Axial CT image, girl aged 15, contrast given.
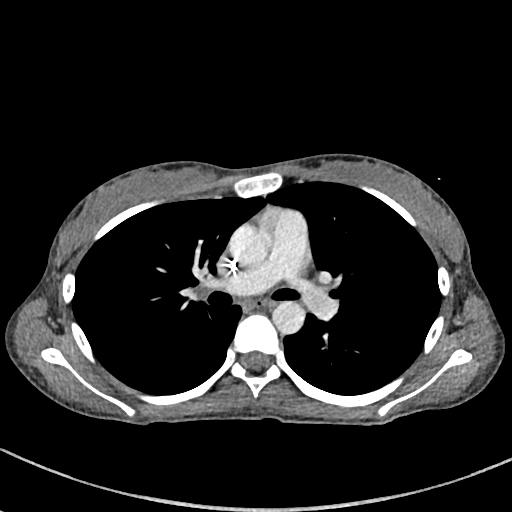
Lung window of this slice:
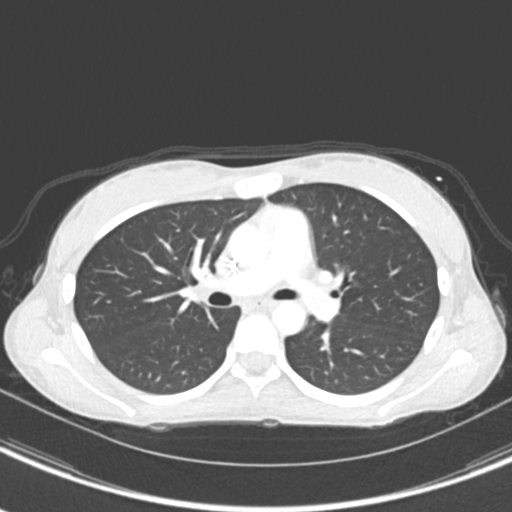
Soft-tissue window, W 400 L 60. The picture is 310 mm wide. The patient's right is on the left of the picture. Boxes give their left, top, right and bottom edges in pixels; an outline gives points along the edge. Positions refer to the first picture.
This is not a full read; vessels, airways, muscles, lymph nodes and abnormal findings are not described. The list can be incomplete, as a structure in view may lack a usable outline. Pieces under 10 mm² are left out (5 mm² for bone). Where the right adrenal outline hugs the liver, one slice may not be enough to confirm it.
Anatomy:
Right breast at outline (187, 165) (208, 168) (214, 171) (217, 177) (206, 183) (124, 203) (105, 217) (63, 260) (56, 261) (58, 232) (79, 212) (94, 191) (139, 171) (169, 170). Right lung: outline (223, 198) (261, 198) (263, 204) (231, 232) (212, 271) (208, 266) (209, 254) (200, 265) (204, 239) (199, 237) (189, 267) (196, 283) (174, 293) (184, 299) (179, 307) (181, 312) (191, 302) (210, 306) (208, 297) (214, 292) (229, 295) (230, 305) (240, 308) (241, 314) (225, 350) (225, 358) (204, 381) (190, 389) (162, 394) (137, 389) (119, 379) (98, 360) (76, 319) (72, 301) (78, 267) (103, 236) (145, 210) (174, 202). Heart: outline (269, 209) (290, 210) (302, 216) (309, 265) (302, 273) (255, 294) (235, 293) (224, 283) (219, 263) (234, 233). Spinal canal at left=243, top=352, right=268, bottom=371. Esophagus: left=251, top=296, right=277, bottom=308. Left lung: outline (308, 182) (351, 186) (380, 200) (421, 237) (437, 267) (439, 309) (420, 351) (397, 376) (364, 393) (342, 395) (321, 389) (300, 376) (289, 365) (284, 353) (284, 339) (301, 330) (308, 315) (329, 322) (340, 308) (340, 299) (333, 297) (331, 292) (338, 289) (344, 274) (340, 271) (333, 275) (316, 266) (308, 220) (299, 209) (278, 202) (280, 190) with a hole (325, 331) (329, 334) (328, 349) (322, 350) (321, 335). Left breast at outline (337, 158) (384, 162) (408, 172) (422, 182) (441, 200) (459, 224) (465, 244) (462, 260) (458, 263) (452, 262) (443, 253) (419, 215) (389, 189) (355, 175) (321, 171) (315, 167) (322, 161). The skeleton is at outline (48, 348) (57, 349) (77, 374) (93, 388) (107, 396) (110, 396) (120, 401) (131, 408) (134, 412) (131, 415) (129, 415) (117, 404) (97, 394) (82, 383) (65, 366) (46, 361) (41, 356) (41, 352); left=62, top=274, right=74, bottom=302; outline (73, 323) (80, 328) (85, 336) (91, 351) (91, 356) (93, 359) (92, 361) (82, 352) (78, 346) (71, 329); outline (152, 202) (154, 203) (153, 205) (127, 217) (101, 236) (96, 238) (95, 236) (99, 230) (118, 214) (131, 207); outline (229, 349) (234, 353) (231, 364) (233, 365) (238, 363) (244, 369) (244, 375) (247, 378) (262, 378) (273, 365) (277, 367) (279, 375) (267, 382) (259, 390) (255, 397) (247, 382) (232, 373) (232, 366) (230, 365) (202, 394) (198, 396) (173, 404) (154, 404) (142, 398) (146, 396) (172, 396) (187, 392) (199, 386) (221, 368) (226, 360); outline (252, 315) (264, 316) (270, 322) (276, 333) (277, 346) (283, 353) (286, 364) (304, 381) (320, 390) (339, 396) (358, 396) (374, 392) (396, 380) (401, 379) (401, 381) (382, 398) (361, 406) (341, 406) (311, 397) (305, 394) (280, 367) (274, 353) (264, 353) (255, 349) (242, 352) (235, 349) (234, 340) (238, 326); left=235, top=173, right=281, bottom=197; outline (365, 187) (368, 189) (376, 190) (399, 204) (413, 218) (415, 224) (411, 224) (396, 210) (379, 197) (365, 190); outline (458, 349) (462, 349) (471, 354) (471, 359) (468, 362) (451, 366) (445, 369) (423, 389) (414, 395) (394, 404) (383, 415) (380, 415) (378, 411) (382, 406) (393, 400) (414, 392) (427, 383) (443, 367) (451, 355); outline (439, 317) (443, 319) (442, 330) (433, 347) (428, 352) (426, 352) (426, 337) (430, 328); left=438, top=267, right=450, bottom=294. Outer skin contour at outline (328, 153) (371, 156) (407, 170) (434, 190) (459, 221) (467, 239) (473, 271) (504, 338) (504, 353) (499, 367) (490, 381) (468, 400) (452, 407) (420, 411) (376, 425) (288, 423) (267, 419) (134, 424) (91, 417) (60, 405) (39, 390) (11, 359) (3, 340) (10, 318) (38, 282) (54, 237) (65, 218) (84, 197) (104, 182) (124, 172) (161, 162) (189, 160) (244, 168).